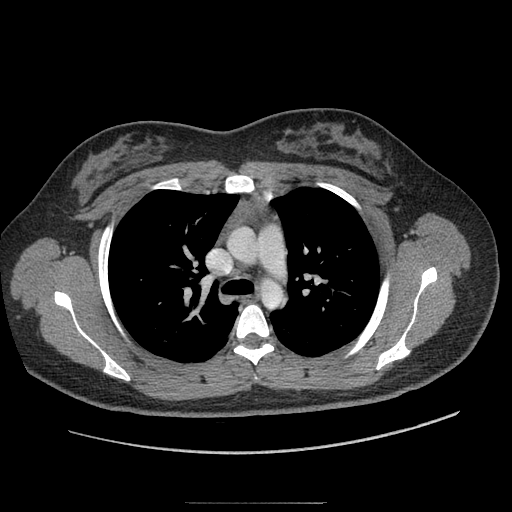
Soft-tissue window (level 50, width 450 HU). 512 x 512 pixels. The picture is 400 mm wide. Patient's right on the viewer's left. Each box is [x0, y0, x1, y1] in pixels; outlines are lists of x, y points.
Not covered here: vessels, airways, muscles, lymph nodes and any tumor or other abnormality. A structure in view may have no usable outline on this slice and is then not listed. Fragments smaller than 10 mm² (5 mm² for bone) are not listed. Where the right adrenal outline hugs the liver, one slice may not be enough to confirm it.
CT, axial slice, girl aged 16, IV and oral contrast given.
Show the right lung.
Outline 155,190 205,196 233,194 238,198 203,257 206,271 197,282 197,302 191,306 193,292 189,285 181,288 183,305 188,309 181,323 194,317 203,326 207,323 200,312 213,285 217,288 217,300 222,305 237,305 237,314 224,345 202,361 178,361 153,353 141,345 122,322 110,293 108,259 114,233 126,214 with a hole 201,215 203,217 193,226 192,224 with a hole 183,243 200,262 199,274 190,270 191,263 181,251 with a hole 171,263 185,269 182,272 169,268.
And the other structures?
Right breast: outline 136,121 162,121 203,129 214,138 215,151 201,159 139,169 114,181 82,207 74,210 56,208 49,198 49,185 64,158 98,132
Esophagus: [241, 295, 258, 303]
Left breast: outline 309,108 348,110 383,126 413,154 415,169 410,180 402,185 389,186 337,165 262,157 245,148 243,134 250,124 276,113
Spinal canal: outline 249,334 258,335 262,341 261,345 256,348 247,347 244,344 244,339
Left lung: outline 298,188 321,188 352,206 373,242 379,268 377,296 363,328 351,340 320,355 303,355 287,347 278,338 270,318 290,299 286,235 272,202 with a hole 303,242 310,250 306,256 301,252 with a hole 305,271 326,277 331,287 350,295 332,294 323,284 311,286 301,275 with a hole 303,287 311,290 305,297 301,294
Bones: outline 57,291 63,292 69,297 75,321 80,329 125,371 129,376 129,379 123,379 104,371 106,365 105,358 102,353 79,332 71,312 65,307 60,306 55,302 54,293; outline 107,228 111,230 111,238 107,253 106,266 107,286 111,309 115,320 121,330 118,328 112,319 104,301 99,283 99,246 103,233; outline 175,178 177,179 177,182 180,187 179,189 166,187 154,188 154,186 161,182 166,182; outline 235,175 247,176 253,183 253,189 251,191 228,192 226,190 226,180 229,177; outline 264,344 269,344 273,347 273,350 264,354 255,364 251,360 234,351 234,348 239,345 242,345 248,349 258,349; outline 249,305 257,306 261,311 269,331 265,337 259,335 254,331 249,332 242,338 239,338 237,336 236,332 238,321 244,309; outline 321,183 330,184 343,190 354,199 358,206 352,204 333,191 319,185; outline 386,281 388,283 387,300 380,322 368,340 357,351 350,353 359,341 360,336 369,323 376,307 382,285; outline 431,267 435,268 437,278 435,281 430,282 420,293 417,299 415,317 411,324 411,328 405,333 404,344 406,348 409,350 409,352 405,356 388,362 379,369 377,369 376,366 380,355 393,347 399,341 412,320 412,317 414,315 414,300 420,288 421,275
Skin surface: outline 301,108 339,108 374,120 457,185 484,215 495,240 499,283 489,320 461,362 418,389 378,403 302,413 217,418 152,416 102,409 62,393 28,370 14,338 1,292 1,232 74,148 102,130 129,122 156,120 209,130 230,130 272,114